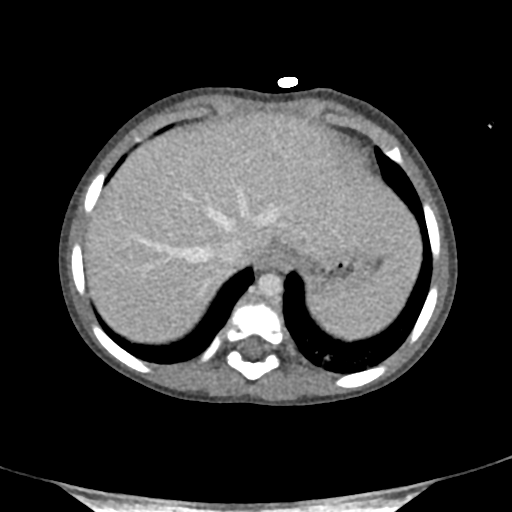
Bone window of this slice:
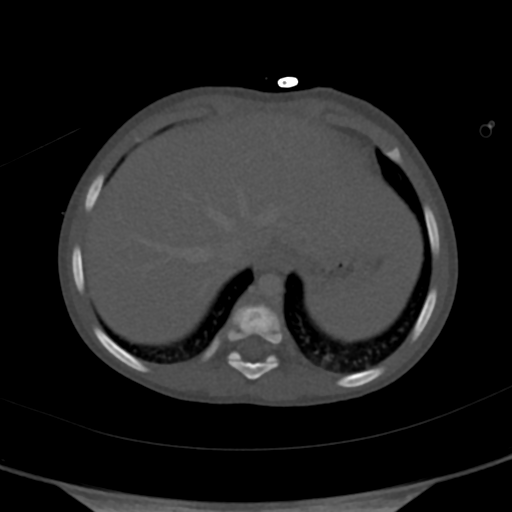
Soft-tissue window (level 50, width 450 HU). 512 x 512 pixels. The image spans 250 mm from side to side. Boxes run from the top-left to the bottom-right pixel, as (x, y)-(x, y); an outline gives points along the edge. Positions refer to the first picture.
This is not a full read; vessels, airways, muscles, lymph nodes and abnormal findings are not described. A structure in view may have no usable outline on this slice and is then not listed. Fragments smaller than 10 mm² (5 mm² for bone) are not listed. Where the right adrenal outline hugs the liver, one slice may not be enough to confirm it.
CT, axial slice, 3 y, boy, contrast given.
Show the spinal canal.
At (240, 335)-(264, 359).
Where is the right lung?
Outline (248, 266) (254, 273) (252, 284) (237, 301) (225, 325) (210, 344) (192, 359) (172, 364) (145, 361) (121, 347) (103, 327) (102, 322) (135, 342) (159, 344) (175, 340) (194, 326) (221, 285) (233, 274); about 9.2 cm² on this slice.
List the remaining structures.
Liver: outline (252, 112) (316, 118) (343, 133) (370, 159) (371, 171) (404, 205) (417, 228) (420, 259) (415, 278) (392, 253) (382, 258) (342, 253) (320, 262) (278, 240) (271, 240) (264, 245) (258, 258) (231, 271) (219, 283) (196, 320) (182, 334) (153, 343) (136, 341) (121, 334) (98, 311) (87, 278) (86, 237) (100, 197) (129, 155) (147, 142) (192, 124); about 112.6 cm² on this slice
Esophagus: (261, 242)-(291, 270); about 1.6 cm² on this slice
Left lung: outline (425, 241) (431, 260) (427, 292) (411, 328) (393, 351) (376, 363) (366, 361) (361, 369) (349, 371) (341, 369) (329, 351) (319, 359) (315, 356) (309, 358) (300, 350) (284, 317) (285, 284) (290, 274) (295, 274) (301, 281) (303, 308) (317, 330) (344, 346) (365, 342) (385, 332) (406, 307) (420, 276); outline (378, 152) (386, 156) (396, 164) (403, 171) (411, 183) (421, 205) (421, 211) (423, 213) (425, 238) (423, 235) (423, 229) (415, 213) (384, 178) (377, 158); about 14.2 cm² on this slice
Spleen: outline (389, 255) (395, 257) (412, 281) (407, 297) (394, 316) (378, 330) (355, 339) (341, 337) (325, 329) (310, 311) (307, 304) (308, 295) (337, 294) (350, 290) (368, 280); about 11.3 cm² on this slice
Stomach: (308, 254)-(378, 293); about 4.7 cm² on this slice
Skeleton: (72, 247)-(83, 290); (85, 175)-(103, 210); outline (96, 329) (102, 331) (115, 344) (143, 364) (146, 369) (144, 371) (134, 369) (110, 353) (97, 338) (94, 331); (204, 340)-(218, 358); (228, 304)-(281, 343); outline (233, 352) (236, 352) (244, 361) (251, 363) (262, 362) (268, 357) (273, 356) (277, 360) (277, 365) (260, 376) (254, 379) (250, 379) (228, 362) (228, 357); outline (374, 368) (381, 368) (383, 370) (377, 377) (367, 383) (355, 387) (344, 387) (338, 383) (338, 381) (345, 376); (388, 149)-(400, 160); outline (432, 290) (435, 290) (436, 292) (436, 299) (433, 310) (423, 330) (414, 339) (412, 335) (415, 325) (426, 299); outline (426, 207) (428, 207) (433, 213) (437, 224) (437, 230) (439, 235) (439, 249) (436, 253) (432, 249) (428, 233) (428, 227) (424, 211)
Outer skin contour: outline (212, 86) (247, 88) (264, 93) (293, 93) (314, 88) (342, 92) (388, 116) (427, 165) (453, 229) (457, 254) (455, 291) (447, 316) (431, 344) (392, 381) (362, 395) (313, 405) (192, 401) (167, 395) (121, 373) (109, 365) (76, 328) (62, 292) (58, 248) (64, 216) (80, 179) (102, 147) (141, 110) (167, 96)